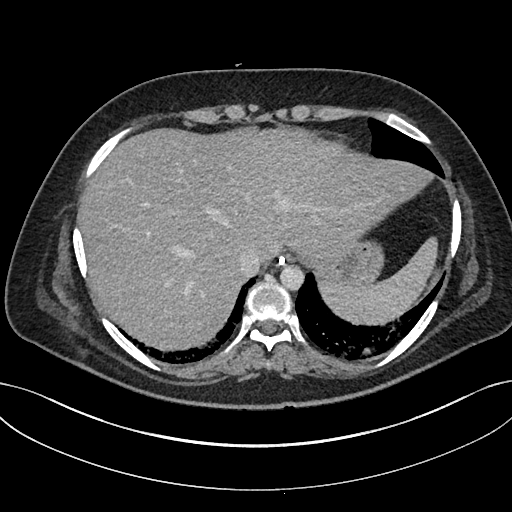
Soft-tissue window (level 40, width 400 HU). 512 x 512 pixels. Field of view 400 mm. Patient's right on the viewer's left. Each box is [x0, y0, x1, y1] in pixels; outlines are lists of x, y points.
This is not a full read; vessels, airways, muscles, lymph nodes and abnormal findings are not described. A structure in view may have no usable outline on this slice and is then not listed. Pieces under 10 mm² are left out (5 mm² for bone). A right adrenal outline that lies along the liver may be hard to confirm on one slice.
CT, axial slice, male aged 15, contrast given.
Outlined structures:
Spinal canal: outline 268,320 273,321 276,326 276,329 272,334 264,333 262,330 263,323. The right lung is at [231, 306, 241, 319]. Left lung: outline 309,275 313,278 319,299 327,309 325,313 327,316 332,314 336,320 346,322 351,326 364,326 375,330 371,334 369,344 349,343 344,339 343,343 345,345 342,348 337,341 332,341 336,347 331,347 329,345 319,345 311,338 302,326 296,311 296,299; outline 371,120 381,122 422,144 437,161 441,168 441,174 406,159 378,157 375,155 372,152; outline 432,292 434,293 432,299 423,310 419,318 410,329 407,330 404,324 404,318 409,316 411,311. The esophagus is at outline 282,253 287,253 290,256 290,259 284,267 277,270 272,265 272,262 277,256. Liver at outline 250,126 302,128 364,156 407,162 434,176 378,224 322,257 312,269 306,268 291,251 279,252 239,287 224,323 201,345 164,350 145,343 110,317 90,278 82,220 92,182 110,153 137,134 175,128 209,135; [430, 268, 441, 284]. The spleen is at outline 431,237 434,237 437,243 431,271 416,299 397,318 381,324 356,324 334,313 325,302 319,288 322,280 349,287 364,287 382,282 399,271. The stomach is at outline 364,239 377,242 383,253 383,265 374,281 367,285 353,286 320,277 316,265 321,260 352,242. Bones: outline 76,229 80,233 84,249 86,262 86,270 84,276 80,270 76,258 76,253 74,250 73,234 74,230; outline 125,130 126,131 117,140 109,153 100,162 98,166 91,173 88,174 88,167 98,150 108,140; outline 103,319 112,324 158,369 155,369 142,363 127,352 111,336 102,321; outline 277,287 282,288 289,298 289,309 286,312 286,314 290,317 296,317 298,325 297,328 303,340 299,340 290,328 290,325 282,318 256,318 251,323 250,327 239,341 226,351 227,348 240,333 244,317 249,317 252,315 252,312 248,306 248,298 250,293 254,289 256,290 256,292 252,299 252,306 255,310 261,312 262,311 260,308 262,306 267,305 274,306 279,314 284,310 286,301 284,296 278,290; outline 254,329 262,335 270,337 279,335 284,330 287,330 290,334 290,339 277,341 269,350 262,341 254,340 250,337 250,334; outline 433,302 436,303 435,311 421,333 401,353 389,361 379,365 411,331; outline 391,114 416,128 427,138 428,142 416,139 387,123 387,120; outline 456,201 460,211 461,228 457,248 452,255 451,241 453,208 454,203. The skin surface is at outline 231,68 333,68 367,72 405,84 434,102 467,137 510,212 510,329 373,393 324,405 257,411 199,407 150,397 63,361 21,337 10,325 3,305 8,269 32,202 70,137 101,106 138,84 171,74.